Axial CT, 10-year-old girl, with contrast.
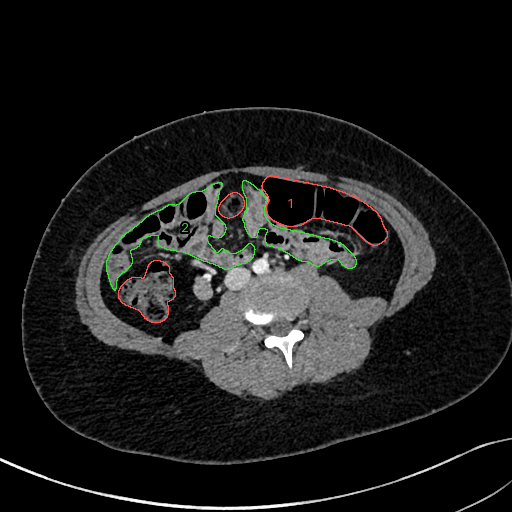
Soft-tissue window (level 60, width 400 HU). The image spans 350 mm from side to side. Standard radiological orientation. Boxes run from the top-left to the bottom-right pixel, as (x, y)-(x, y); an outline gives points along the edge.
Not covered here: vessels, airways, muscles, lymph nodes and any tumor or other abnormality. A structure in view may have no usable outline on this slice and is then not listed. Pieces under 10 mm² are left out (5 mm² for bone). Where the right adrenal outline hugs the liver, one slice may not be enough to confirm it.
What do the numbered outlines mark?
1: large bowel
2: small bowel
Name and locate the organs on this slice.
Small bowel: outline (217, 182) (222, 185) (215, 214) (226, 229) (221, 237) (209, 235) (207, 240) (216, 252) (223, 248) (230, 253) (251, 243) (255, 249) (253, 257) (245, 263) (224, 269) (182, 251) (161, 247) (157, 243) (158, 236) (151, 235) (144, 237) (139, 246) (130, 251) (132, 263) (117, 278) (114, 290) (106, 271) (106, 260) (119, 239) (149, 214) (168, 204) (178, 204) (189, 193) (201, 191); outline (243, 180) (253, 184) (265, 197) (264, 214) (272, 224) (340, 242) (354, 255) (355, 266) (347, 268) (337, 259) (331, 259) (319, 266) (298, 260) (277, 247) (267, 245) (265, 242) (267, 230) (264, 228) (258, 230) (256, 237) (251, 237) (242, 220) (246, 209) (246, 198) (242, 190). Large bowel: (118, 260)-(175, 322); (218, 192)-(244, 218); outline (269, 175) (330, 187) (358, 198) (378, 213) (387, 231) (387, 237) (381, 243) (372, 245) (348, 225) (320, 218) (312, 218) (297, 226) (286, 226) (272, 220) (266, 213) (268, 197) (261, 186). The bone is at (246, 310)-(272, 324); outline (293, 329) (299, 330) (303, 334) (303, 337) (300, 340) (296, 341) (292, 346) (292, 362) (290, 367) (286, 361) (283, 352) (277, 346) (267, 347) (264, 341) (266, 338) (273, 335) (278, 337) (286, 336). The body surface (skin) is at outline (256, 106) (308, 110) (355, 124) (416, 160) (449, 187) (481, 219) (510, 267) (510, 351) (482, 385) (443, 411) (297, 455) (231, 465) (200, 465) (118, 451) (76, 433) (57, 419) (39, 396) (28, 373) (22, 347) (24, 290) (48, 223) (78, 179) (124, 142) (193, 114).